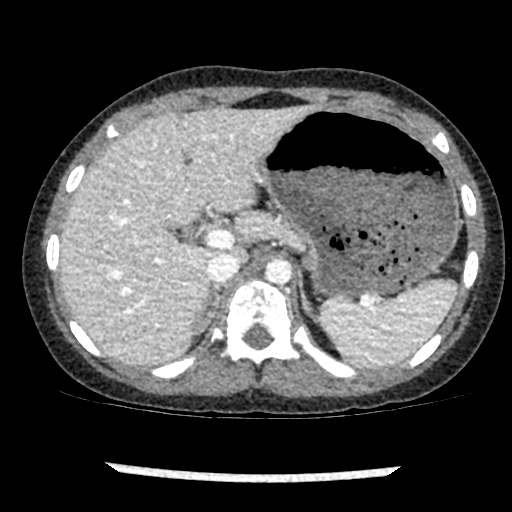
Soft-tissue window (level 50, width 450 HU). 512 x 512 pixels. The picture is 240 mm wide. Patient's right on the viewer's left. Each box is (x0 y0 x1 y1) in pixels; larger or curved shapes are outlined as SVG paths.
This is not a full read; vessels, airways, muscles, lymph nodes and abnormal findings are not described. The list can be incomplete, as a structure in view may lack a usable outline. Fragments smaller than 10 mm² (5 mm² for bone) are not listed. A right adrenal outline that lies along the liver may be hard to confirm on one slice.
Axial CT image, girl aged 7, IV contrast given.
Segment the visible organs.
Spinal canal at (248 329 267 347). The liver is at outline M324 103L327 104L299 114L278 131L262 147L256 160L254 185L258 200L253 207L281 215L292 232L276 240L254 243L247 249L249 257L238 272L227 279L208 282L207 292L193 322L191 343L178 357L162 365L142 366L124 363L106 352L74 314L64 290L60 267L64 233L74 201L84 178L100 156L131 128L155 116L215 108L271 109Z. Spleen at outline M433 279H449L456 283L453 303L427 340L397 363L367 368L351 365L341 357L322 329L320 311L330 300L376 306L391 302L422 282Z; (447 260 461 271). Stomach at outline M320 108H338L373 116L407 130L433 150L451 175L458 206L455 245L440 265L394 293L354 296L317 291L312 284L311 254L306 242L276 207L261 183L258 161L263 149L300 116Z. Pancreas: (286 234 309 270). Duodenum at (197 217 212 228). Right adrenal gland at outline M213 282L217 283L220 287V290L217 293L219 296V301L215 313L207 327L201 333L196 335L194 333L197 327L195 324L196 319L202 309Z. Left adrenal gland at (297 269 313 317). Bones at (46 235 59 268); (66 166 83 191); (70 322 98 354); (108 127 116 136); (154 358 192 377); (213 329 222 337); outline M253 281L268 284L284 296L292 335L299 328H303L314 347L349 367L353 374L348 377L332 374L293 340L291 345L297 353L296 357H267L256 362L247 357L234 359L229 355L226 351V332L230 301L241 286Z with a hole M263 316L271 318L268 323L274 330L275 338L267 347L255 350L243 341L242 335Z; (410 336 440 365); (433 134 448 151); (462 186 475 215); (464 252 477 285). Skin surface at outline M212 65L262 70L331 67L378 74L402 84L431 103L470 144L497 197L507 248V268L499 303L483 340L467 363L445 384L410 401L312 417L186 413L133 405L99 395L74 380L54 359L30 312L22 276L26 228L46 175L74 136L121 96L164 74Z.